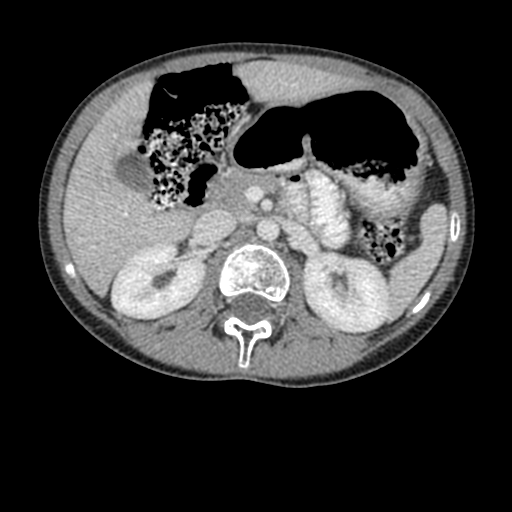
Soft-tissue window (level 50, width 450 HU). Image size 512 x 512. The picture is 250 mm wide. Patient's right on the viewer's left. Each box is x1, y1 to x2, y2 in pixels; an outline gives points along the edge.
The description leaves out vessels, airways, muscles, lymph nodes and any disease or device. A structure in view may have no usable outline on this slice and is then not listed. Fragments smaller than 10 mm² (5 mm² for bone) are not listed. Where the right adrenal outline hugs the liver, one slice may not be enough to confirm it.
Pediatric CT, axial slice, 7 y, female, IV and oral contrast given.
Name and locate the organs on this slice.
Liver at outline [151, 77, 154, 79, 138, 143, 115, 157, 113, 170, 122, 183, 149, 197, 160, 210, 190, 207, 194, 215, 184, 238, 150, 241, 132, 248, 115, 267, 104, 298, 87, 286, 70, 255, 61, 221, 63, 193, 72, 161, 85, 136, 128, 90]; outline [266, 59, 280, 59, 329, 72, 362, 76, 368, 78, 372, 85, 329, 87, 290, 100, 257, 100, 236, 74, 234, 62, 246, 63]. The right kidney is at outline [168, 242, 174, 242, 178, 246, 182, 257, 195, 258, 203, 264, 203, 279, 198, 290, 185, 303, 153, 318, 133, 317, 117, 310, 112, 303, 112, 291, 121, 267, 141, 249] with a hole [171, 259, 179, 261, 175, 269, 165, 275, 163, 264]. The gallbladder is at outline [137, 151, 143, 153, 151, 173, 153, 190, 149, 194, 147, 194, 137, 187, 122, 182, 117, 171, 118, 160, 124, 154]. Large intestine: outline [223, 62, 231, 64, 233, 74, 255, 102, 256, 109, 233, 134, 224, 158, 194, 160, 187, 173, 182, 200, 170, 207, 159, 207, 153, 200, 157, 188, 150, 161, 143, 149, 156, 79, 164, 73]; outline [363, 217, 383, 223, 400, 219, 404, 223, 406, 230, 406, 244, 402, 255, 387, 265, 382, 265, 367, 255, 361, 246, 358, 236, 359, 222]. The duodenum is at outline [202, 161, 211, 162, 215, 165, 216, 170, 209, 175, 205, 181, 204, 196, 202, 200, 197, 205, 191, 206, 186, 201, 188, 181, 190, 173, 194, 166]. Pancreas: outline [229, 171, 240, 171, 250, 174, 275, 173, 279, 178, 279, 182, 272, 188, 253, 186, 245, 192, 246, 200, 256, 210, 255, 213, 248, 216, 240, 216, 220, 207, 201, 208, 200, 204, 207, 194, 208, 180, 219, 173]. Spinal canal at outline [242, 293, 255, 294, 262, 297, 265, 300, 267, 310, 262, 318, 256, 321, 246, 321, 239, 318, 234, 313, 232, 303, 234, 299, 239, 294]. The stomach is at outline [356, 88, 377, 88, 399, 102, 415, 117, 427, 139, 429, 164, 423, 186, 413, 202, 394, 219, 383, 220, 361, 209, 349, 192, 311, 155, 305, 154, 263, 170, 246, 170, 234, 164, 234, 138, 266, 108, 300, 105]. The small intestine is at outline [306, 168, 321, 171, 341, 190, 349, 223, 349, 234, 342, 247, 322, 245, 318, 251, 306, 252, 294, 248, 286, 237, 278, 215, 281, 180]. The left kidney is at outline [313, 257, 333, 260, 340, 274, 348, 271, 346, 260, 350, 257, 363, 258, 376, 267, 388, 299, 387, 313, 376, 326, 349, 332, 329, 322, 310, 306, 305, 292, 304, 266, 306, 260]. The spleen is at outline [434, 204, 440, 204, 447, 213, 448, 224, 443, 249, 437, 263, 422, 286, 401, 313, 394, 320, 389, 320, 391, 310, 390, 272, 399, 261, 418, 250, 422, 245, 421, 220, 425, 212]. Bones at outline [246, 244, 266, 247, 283, 261, 289, 284, 284, 296, 279, 301, 256, 293, 256, 290, 229, 296, 221, 291, 219, 283, 224, 263, 234, 250]; outline [231, 317, 235, 317, 247, 325, 253, 325, 259, 321, 265, 320, 271, 327, 271, 333, 267, 337, 260, 337, 253, 343, 250, 351, 251, 362, 246, 367, 242, 367, 239, 365, 240, 341, 235, 335, 227, 333, 224, 329, 225, 321]; x1=412 y1=292 x2=429 y2=312; x1=449 y1=214 x2=460 y2=240. The skin surface is at outline [229, 42, 313, 46, 344, 52, 383, 66, 422, 89, 440, 109, 459, 142, 474, 200, 473, 244, 465, 275, 450, 305, 429, 332, 404, 354, 374, 371, 339, 383, 298, 388, 245, 380, 195, 380, 167, 375, 139, 365, 100, 342, 68, 311, 50, 282, 38, 230, 40, 185, 52, 146, 72, 112, 96, 87, 130, 66, 185, 48].